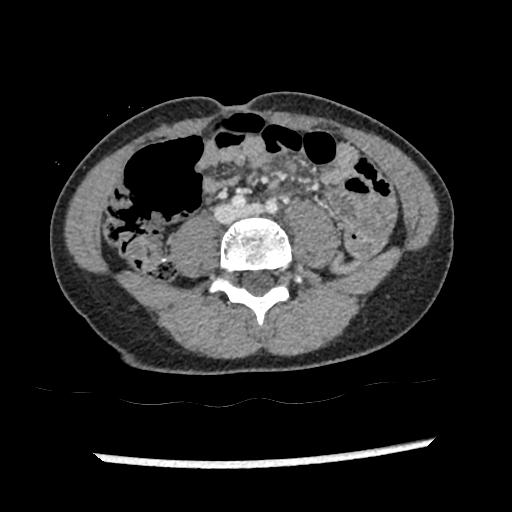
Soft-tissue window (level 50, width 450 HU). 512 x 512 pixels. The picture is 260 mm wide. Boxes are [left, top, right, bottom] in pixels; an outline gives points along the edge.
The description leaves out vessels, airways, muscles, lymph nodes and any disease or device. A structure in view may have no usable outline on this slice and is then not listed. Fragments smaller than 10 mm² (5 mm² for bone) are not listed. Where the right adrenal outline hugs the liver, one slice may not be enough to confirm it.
Pediatric CT, axial slice, 10-year-old girl, with intravenous contrast.
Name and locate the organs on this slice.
[{"structure": "large intestine", "location": ["outline 187,134 199,134 204,142 204,151 195,166 203,177 202,201 192,215 162,228 162,250 174,261 177,274 169,281 160,282 131,266 105,240 103,215 110,193 133,152 152,142", "[206, 112, 266, 136]", "outline 338,252 341,252 343,254 346,262 357,260 362,262 363,265 356,271 346,275 334,274 331,272 330,266 335,255"]},
{"structure": "small intestine", "location": ["outline 271,123 300,132 326,130 335,139 359,148 386,176 397,199 398,213 381,250 365,259 347,251 344,246 345,225 330,202 321,179 321,169 311,164 302,153 276,154 269,172 240,166 232,160 220,161 217,166 204,170 197,167 208,140 219,130 257,135", "outline 237,175 239,175 240,177 234,186 222,186 217,192 214,199 209,204 206,204 204,202 205,176 210,176 215,181 220,182"]},
{"structure": "bones", "location": ["outline 218,279 226,280 234,287 243,288 256,297 263,296 275,287 283,286 287,290 288,296 286,299 278,301 268,308 264,314 263,321 260,324 257,321 256,314 250,307 244,303 230,301 227,294 221,289 215,291 210,290 212,284", "outline 252,218 265,218 274,222 287,236 291,259 284,267 229,271 220,264 224,234 233,224", "[296, 276, 301, 282]"]},
{"structure": "skin surface", "location": ["outline 274,92 312,94 362,112 403,137 433,166 447,188 453,209 453,251 439,293 422,318 396,341 346,361 291,371 218,375 155,372 131,365 91,329 69,303 56,278 50,250 50,225 64,185 101,139 152,106 178,98 204,97 239,108"]}]